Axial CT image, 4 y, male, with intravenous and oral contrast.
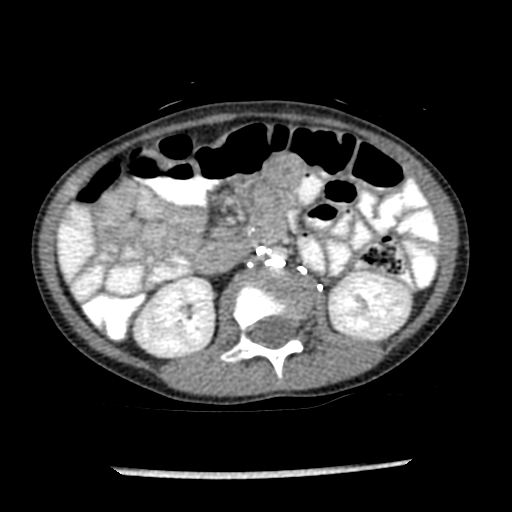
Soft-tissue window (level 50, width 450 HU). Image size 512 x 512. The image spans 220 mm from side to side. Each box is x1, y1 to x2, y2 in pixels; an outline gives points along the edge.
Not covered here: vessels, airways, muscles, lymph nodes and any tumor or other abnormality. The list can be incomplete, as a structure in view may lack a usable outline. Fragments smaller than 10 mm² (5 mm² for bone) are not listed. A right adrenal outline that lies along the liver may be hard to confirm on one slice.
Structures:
The small intestine is at outline [123, 180, 139, 185, 172, 208, 208, 210, 203, 244, 195, 253, 190, 275, 164, 279, 149, 290, 141, 289, 134, 293, 118, 294, 102, 287, 81, 303, 72, 293, 58, 265, 60, 221, 68, 205, 93, 208]; outline [278, 156, 291, 157, 324, 178, 346, 176, 362, 188, 380, 193, 395, 192, 407, 178, 413, 178, 429, 201, 438, 232, 437, 268, 429, 283, 421, 290, 418, 287, 408, 252, 399, 236, 391, 230, 379, 232, 362, 245, 352, 254, 343, 271, 333, 277, 301, 263, 293, 236, 287, 235, 273, 242, 258, 239, 250, 219, 253, 184, 267, 163]; 49.5 cm². Large intestine at outline [245, 114, 314, 120, 359, 132, 402, 163, 403, 180, 396, 187, 377, 189, 344, 171, 330, 176, 317, 166, 308, 166, 291, 153, 277, 153, 267, 158, 255, 175, 234, 175, 213, 185, 208, 193, 207, 206, 202, 208, 168, 203, 127, 176, 120, 177, 93, 204, 77, 204, 68, 200, 106, 161, 139, 140]; outline [104, 292, 116, 297, 128, 297, 142, 292, 146, 294, 146, 298, 143, 302, 128, 317, 128, 329, 121, 340, 114, 339, 104, 334, 95, 325, 83, 308, 84, 304, 90, 302, 96, 296]; outline [388, 233, 394, 234, 403, 247, 414, 289, 403, 280, 380, 271, 367, 268, 357, 268, 349, 271, 352, 260, 361, 249, 382, 235]; 36.8 cm². Right kidney: outline [188, 277, 197, 278, 212, 287, 214, 327, 209, 341, 197, 351, 175, 357, 163, 357, 145, 350, 137, 342, 133, 331, 140, 312, 160, 289]; 9.3 cm². Duodenum: outline [254, 238, 255, 244, 253, 248, 245, 256, 228, 268, 216, 273, 201, 273, 198, 270, 196, 265, 196, 259, 202, 249, 208, 244, 229, 246, 239, 244]; 2.3 cm². The pancreas is at x1=211 y1=226 x2=247 y2=241. Spinal canal: x1=251 y1=317 x2=293 y2=348. Left kidney at outline [356, 271, 373, 272, 395, 279, 409, 291, 410, 308, 405, 320, 385, 337, 358, 337, 344, 333, 332, 324, 328, 310, 330, 294, 346, 276]; 8.3 cm². Bones: outline [242, 335, 251, 342, 269, 349, 279, 349, 291, 340, 297, 340, 301, 344, 302, 349, 299, 352, 289, 353, 284, 358, 281, 376, 279, 377, 273, 364, 264, 355, 258, 354, 249, 358, 243, 357, 234, 361, 226, 361, 221, 358, 223, 354, 230, 351, 240, 342]; outline [246, 286, 257, 288, 265, 294, 271, 296, 276, 302, 284, 306, 282, 311, 266, 315, 242, 329, 234, 316, 234, 312, 238, 295, 241, 290]. The skin surface is at outline [260, 100, 305, 102, 342, 110, 396, 136, 431, 162, 454, 191, 465, 217, 469, 255, 463, 289, 444, 321, 415, 352, 366, 384, 325, 396, 239, 405, 204, 405, 170, 399, 100, 366, 78, 350, 57, 327, 42, 300, 34, 276, 31, 244, 36, 217, 59, 178, 81, 159, 115, 138, 185, 108].